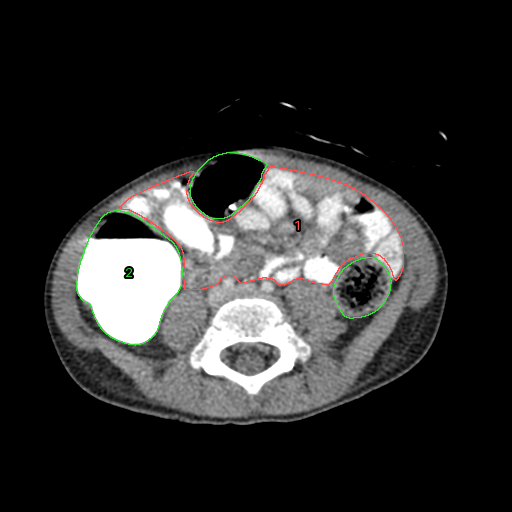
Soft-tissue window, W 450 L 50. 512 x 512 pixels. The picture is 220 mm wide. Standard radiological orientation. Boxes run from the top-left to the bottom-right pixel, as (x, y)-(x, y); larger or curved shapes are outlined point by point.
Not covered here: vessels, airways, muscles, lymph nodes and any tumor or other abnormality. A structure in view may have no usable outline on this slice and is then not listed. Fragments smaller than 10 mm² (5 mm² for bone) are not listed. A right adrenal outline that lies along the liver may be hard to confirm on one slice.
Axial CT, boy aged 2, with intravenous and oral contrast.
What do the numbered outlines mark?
1: small intestine
2: large intestine
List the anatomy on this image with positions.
- Large intestine: outline (113, 210) (133, 214) (155, 228) (174, 243) (181, 260) (181, 286) (165, 308) (157, 331) (147, 341) (135, 345) (106, 334) (98, 325) (90, 305) (80, 298) (76, 290) (78, 268) (88, 238) (100, 218); outline (226, 152) (246, 154) (264, 161) (267, 165) (252, 195) (242, 206) (227, 217) (211, 218) (193, 203) (189, 191) (190, 184) (197, 170) (208, 159); outline (365, 257) (374, 257) (383, 264) (391, 280) (390, 290) (385, 301) (377, 310) (365, 316) (349, 318) (342, 314) (334, 299) (334, 283) (344, 267) (355, 260)
- Small intestine: outline (269, 166) (341, 182) (379, 206) (401, 237) (403, 267) (398, 278) (394, 279) (389, 266) (379, 255) (363, 253) (342, 264) (329, 284) (297, 278) (284, 285) (265, 277) (240, 283) (232, 275) (226, 275) (209, 287) (184, 289) (184, 258) (179, 245) (145, 218) (120, 208) (131, 196) (193, 171) (186, 190) (189, 202) (204, 217) (222, 222) (251, 199)
- Skeleton: outline (237, 298) (262, 298) (272, 302) (282, 314) (281, 323) (287, 323) (294, 334) (309, 347) (304, 359) (298, 356) (291, 369) (266, 381) (256, 393) (249, 393) (224, 375) (210, 374) (201, 366) (196, 368) (191, 363) (192, 352) (212, 325) (219, 309) with a hole (239, 341) (270, 343) (279, 348) (280, 357) (263, 372) (252, 376) (240, 374) (219, 358) (223, 348)
- Outer skin contour: outline (252, 144) (295, 148) (343, 162) (392, 189) (420, 214) (441, 247) (447, 272) (443, 313) (429, 348) (415, 365) (389, 383) (342, 405) (292, 421) (189, 423) (138, 413) (91, 395) (66, 370) (46, 321) (46, 277) (63, 238) (86, 213) (110, 194) (161, 164) (211, 148)